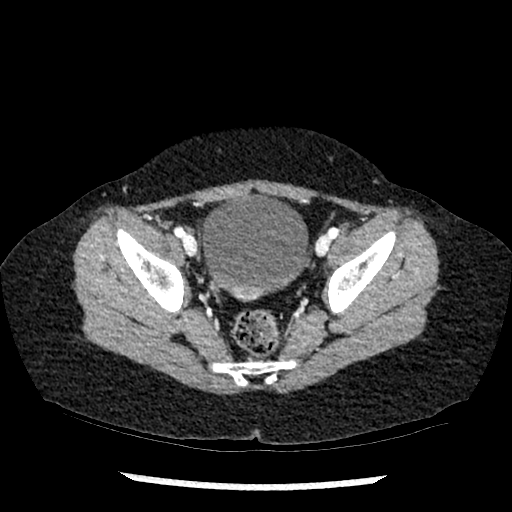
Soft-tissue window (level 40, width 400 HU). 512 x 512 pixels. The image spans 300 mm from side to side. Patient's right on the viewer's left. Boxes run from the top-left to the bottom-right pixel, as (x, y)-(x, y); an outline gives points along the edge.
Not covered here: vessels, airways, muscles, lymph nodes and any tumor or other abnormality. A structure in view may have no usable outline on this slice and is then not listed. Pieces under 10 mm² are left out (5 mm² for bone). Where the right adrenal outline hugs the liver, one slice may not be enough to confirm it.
Pediatric CT, axial slice, 8 y, girl, contrast-enhanced.
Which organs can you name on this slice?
Urinary bladder, rectum and uterus and cervix.
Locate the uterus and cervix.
Outline (213, 278) (243, 286) (258, 288) (272, 287) (274, 291) (262, 296) (255, 301) (243, 301) (237, 299) (227, 292); about 2.3 cm² on this slice.
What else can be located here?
Urinary bladder: outline (253, 194) (277, 199) (293, 208) (302, 217) (308, 233) (306, 251) (297, 269) (286, 279) (271, 285) (249, 285) (214, 277) (204, 260) (203, 228) (207, 214) (225, 201); about 27.3 cm² on this slice
Rectum: outline (249, 308) (270, 310) (276, 321) (279, 344) (273, 353) (265, 357) (258, 357) (243, 350) (232, 340) (230, 335) (239, 313) (242, 310); about 6.6 cm² on this slice
Skeleton: outline (120, 229) (128, 233) (147, 251) (169, 262) (179, 271) (183, 281) (184, 294) (178, 310) (172, 312) (163, 308) (143, 286) (121, 252) (117, 242) (117, 233); outline (281, 361) (294, 361) (296, 364) (294, 367) (291, 368) (280, 368) (276, 370) (263, 371) (260, 373) (242, 373) (241, 376) (247, 382) (245, 385) (239, 385) (234, 380) (233, 376) (229, 373) (214, 371) (212, 367) (215, 363) (242, 364) (248, 362) (274, 363); (266, 374)-(276, 383); outline (391, 231) (395, 236) (394, 244) (383, 265) (346, 308) (340, 312) (334, 312) (329, 305) (327, 294) (328, 284) (333, 273)
Outer skin contour: outline (262, 125) (301, 127) (330, 136) (361, 154) (394, 182) (430, 198) (510, 247) (510, 297) (493, 349) (472, 390) (462, 400) (421, 421) (341, 441) (293, 446) (255, 441) (167, 439) (84, 417) (48, 400) (30, 375) (16, 343) (1, 298) (1, 261) (32, 230) (91, 190) (132, 171) (168, 146) (209, 130)